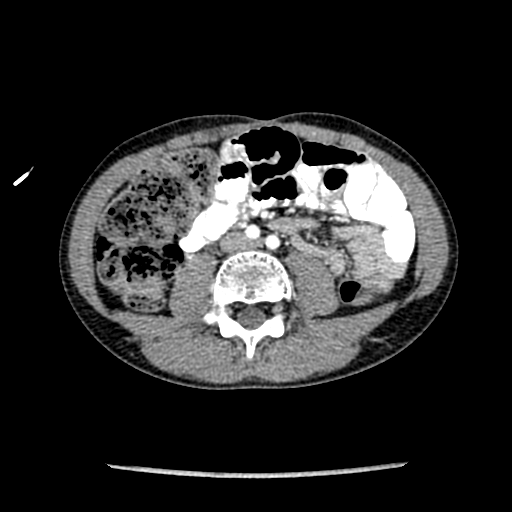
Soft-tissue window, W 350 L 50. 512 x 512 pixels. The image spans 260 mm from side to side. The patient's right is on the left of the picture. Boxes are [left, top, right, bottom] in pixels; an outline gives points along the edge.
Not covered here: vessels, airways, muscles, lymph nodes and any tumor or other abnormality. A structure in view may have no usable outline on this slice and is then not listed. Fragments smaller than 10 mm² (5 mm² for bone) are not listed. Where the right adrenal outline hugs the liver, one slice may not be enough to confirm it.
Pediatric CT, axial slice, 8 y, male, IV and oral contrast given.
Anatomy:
[{"structure": "small intestine", "location": ["outline 260,126 353,146 369,153 385,167 404,193 415,221 413,253 401,277 382,278 354,268 334,267 317,255 292,245 269,222 285,216 311,216 320,225 310,228 306,232 307,238 330,247 337,242 330,231 332,227 356,227 359,224 354,219 292,206 265,209 242,219 222,237 196,251 182,249 180,241 203,213 219,177 228,136"]},
{"structure": "large intestine", "location": ["outline 186,146 209,147 221,160 207,199 195,220 177,240 177,248 184,255 183,269 160,311 143,314 122,309 105,294 94,266 93,244 100,214 119,187 138,170", "outline 348,270 391,282 394,286 391,289 363,303 348,308 341,303 337,293 337,277 341,272"]},
{"structure": "skeleton", "location": ["outline 209,313 213,313 216,317 224,313 230,319 237,322 247,330 257,329 265,321 276,317 283,325 284,331 281,335 277,337 269,334 262,336 256,342 253,354 249,357 246,354 246,343 244,339 237,334 228,337 223,336 220,332 219,323 216,319 208,322 204,318 206,314", "outline 248,250 258,250 277,261 291,283 289,297 283,296 275,301 261,300 251,303 236,300 223,304 214,299 212,285 216,281 216,274 222,262 237,252"]},
{"structure": "outer skin contour", "location": ["outline 301,112 336,114 372,128 406,150 436,185 455,227 457,267 449,294 433,321 412,343 389,359 344,378 303,387 188,387 144,373 108,351 75,313 64,290 59,266 60,238 66,216 96,166 132,136 180,118 230,114 270,123"]}]